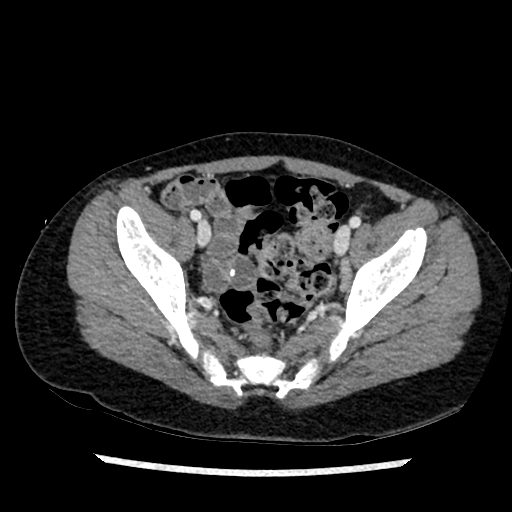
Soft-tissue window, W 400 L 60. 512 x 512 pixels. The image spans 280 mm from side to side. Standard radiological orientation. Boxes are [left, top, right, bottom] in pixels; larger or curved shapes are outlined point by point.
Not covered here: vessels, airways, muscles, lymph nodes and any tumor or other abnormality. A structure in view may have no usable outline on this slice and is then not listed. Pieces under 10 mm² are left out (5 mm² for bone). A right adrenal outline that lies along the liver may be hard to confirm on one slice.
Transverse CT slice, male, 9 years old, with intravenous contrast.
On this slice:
Small intestine: outline 180,173 218,180 228,205 242,222 235,249 249,257 255,267 254,281 248,288 229,286 215,294 207,294 202,290 201,255 213,235 211,217 200,204 173,209 160,200 163,187; 15.4 cm². Large intestine at outline 250,174 298,174 321,178 342,188 350,204 332,242 330,262 335,271 332,291 320,297 294,324 273,323 270,328 274,343 263,348 254,348 243,329 227,319 218,305 218,296 222,292 229,288 247,290 253,286 258,274 253,259 237,249 243,220 230,205 224,190 228,180; 44.8 cm². Bones: outline 124,206 137,213 148,235 174,258 181,268 186,294 185,314 198,345 196,357 182,345 175,326 162,313 122,257 117,240 116,222 118,212; outline 205,353 213,356 217,360 225,372 225,377 228,380 245,380 245,382 242,383 239,387 242,392 240,395 231,385 216,385 210,380 212,375 204,366; [237, 356, 284, 383]; outline 313,360 315,361 314,365 316,366 316,368 309,385 306,388 293,387 282,397 278,397 276,394 280,388 276,384 274,384 274,382 276,380 287,382 293,381 300,370; outline 419,227 425,232 426,243 414,277 367,323 348,337 343,350 332,360 330,346 346,320 347,299 358,270 387,251 407,230. Skin surface at outline 242,131 326,136 368,150 450,196 488,233 510,261 510,298 497,338 479,379 456,411 400,434 381,438 358,437 321,445 205,440 133,421 84,395 48,384 29,366 16,335 16,292 26,259 49,220 80,189 113,168 188,142.